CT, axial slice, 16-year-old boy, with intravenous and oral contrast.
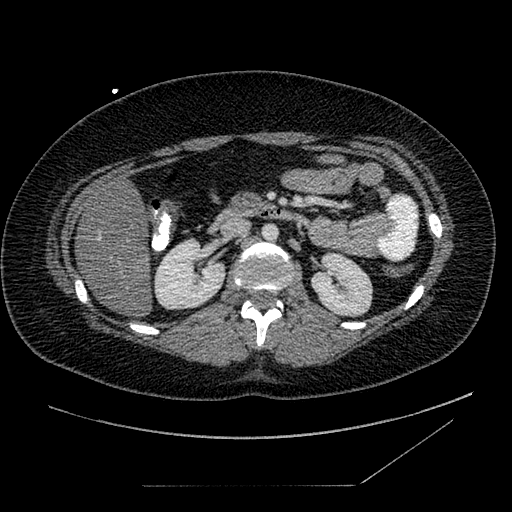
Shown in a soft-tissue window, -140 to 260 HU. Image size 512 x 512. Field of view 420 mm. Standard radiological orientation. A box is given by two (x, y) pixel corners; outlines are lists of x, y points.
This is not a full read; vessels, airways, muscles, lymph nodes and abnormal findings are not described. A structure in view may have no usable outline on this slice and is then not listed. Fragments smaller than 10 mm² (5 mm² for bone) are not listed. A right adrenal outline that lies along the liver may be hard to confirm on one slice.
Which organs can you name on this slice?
Spinal canal, liver, duodenum, small intestine, large intestine, right kidney and left kidney.
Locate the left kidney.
Outline (327, 252) (339, 254) (353, 261) (369, 278) (372, 297) (371, 304) (364, 313) (354, 316) (339, 315) (330, 311) (321, 302) (310, 281) (320, 268) (322, 256).
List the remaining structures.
Spinal canal: outline (259, 290) (266, 290) (271, 295) (272, 301) (270, 305) (265, 308) (257, 308) (252, 303) (251, 298) (253, 293)
Liver: outline (116, 179) (127, 180) (136, 187) (147, 227) (151, 309) (137, 318) (98, 301) (80, 272) (75, 257) (74, 240) (83, 203) (99, 186)
Duodenum: outline (241, 192) (250, 192) (274, 204) (305, 216) (309, 221) (309, 227) (305, 227) (297, 222) (286, 219) (268, 219) (242, 215) (225, 220) (216, 231) (211, 232) (209, 228) (212, 222) (224, 210) (231, 200)
Small intestine: outline (207, 185) (212, 186) (217, 190) (221, 200) (220, 204) (215, 205) (210, 201) (205, 190) (205, 187); outline (347, 161) (360, 164) (378, 162) (386, 184) (394, 191) (409, 195) (415, 202) (416, 240) (407, 257) (398, 260) (363, 257) (326, 249) (309, 238) (311, 225) (318, 216) (349, 221) (383, 209) (380, 198) (368, 187) (359, 185) (349, 195) (327, 195) (293, 191) (281, 181) (281, 174) (286, 170) (328, 168) (328, 164)
Large intestine: outline (163, 194) (168, 194) (179, 200) (182, 205) (182, 212) (179, 222) (167, 247) (162, 251) (155, 252) (152, 250) (150, 245) (148, 204) (151, 199); outline (408, 263) (411, 263) (413, 265) (413, 271) (407, 275) (391, 278) (383, 275) (382, 273) (382, 267) (384, 264) (401, 266)
Right kidney: outline (185, 240) (196, 241) (201, 254) (206, 259) (222, 262) (223, 283) (216, 293) (200, 305) (186, 309) (167, 309) (158, 302) (154, 292) (156, 271) (167, 253)
Bones: (76, 282)-(85, 300); outline (134, 324) (148, 326) (154, 329) (155, 332) (143, 333) (137, 331) (132, 327); outline (246, 302) (249, 302) (261, 314) (264, 314) (273, 308) (278, 309) (280, 312) (279, 317) (273, 320) (268, 325) (265, 333) (265, 338) (261, 344) (259, 344) (256, 340) (255, 322) (251, 318) (244, 317) (242, 315) (242, 307); outline (259, 242) (268, 242) (279, 247) (286, 254) (286, 258) (285, 259) (280, 255) (274, 253) (269, 253) (264, 256) (254, 254) (245, 258) (243, 256) (244, 251) (250, 246); (344, 322)-(363, 329); outline (419, 286) (423, 288) (420, 297) (413, 304) (408, 306) (408, 300); outline (432, 215) (435, 215) (437, 217) (441, 225) (441, 233) (439, 235) (435, 234) (430, 227) (430, 216)
Skin surface: outline (235, 70) (303, 74) (382, 95) (437, 129) (470, 164) (491, 207) (495, 257) (481, 314) (465, 340) (444, 359) (392, 383) (347, 395) (307, 401) (281, 401) (248, 395) (212, 403) (186, 403) (143, 397) (100, 385) (43, 361) (22, 340) (10, 319) (1, 291) (1, 233) (20, 187) (41, 156) (76, 122) (118, 95) (184, 76)